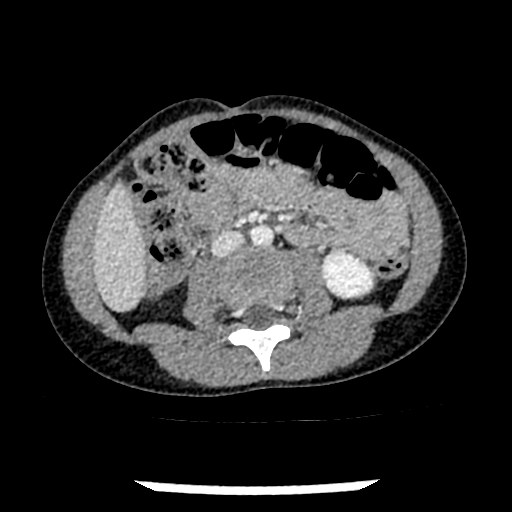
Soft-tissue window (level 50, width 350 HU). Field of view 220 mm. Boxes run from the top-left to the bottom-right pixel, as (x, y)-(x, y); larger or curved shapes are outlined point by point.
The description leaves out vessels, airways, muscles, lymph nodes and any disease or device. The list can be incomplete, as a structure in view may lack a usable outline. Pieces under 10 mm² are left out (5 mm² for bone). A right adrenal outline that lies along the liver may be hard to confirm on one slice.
Axial CT image, 5-year-old female, contrast-enhanced.
Outlined structures:
Liver: outline (118, 181) (127, 194) (145, 255) (144, 290) (136, 305) (127, 311) (116, 311) (107, 305) (98, 291) (93, 273) (98, 220) (109, 192)
Small intestine: outline (271, 159) (300, 168) (319, 185) (343, 190) (350, 198) (363, 202) (377, 202) (384, 192) (398, 189) (409, 209) (409, 247) (382, 255) (372, 263) (342, 247) (320, 244) (302, 251) (286, 239) (286, 225) (298, 223) (331, 231) (334, 224) (325, 214) (299, 204) (267, 204) (248, 208) (236, 216) (226, 230) (212, 238) (199, 221) (197, 200) (200, 194) (211, 189) (213, 172) (227, 167) (259, 169)
Large intestine: outline (237, 113) (259, 113) (314, 122) (357, 138) (385, 165) (396, 186) (393, 190) (384, 190) (377, 200) (366, 201) (348, 195) (341, 187) (323, 185) (304, 168) (277, 157) (269, 158) (259, 167) (229, 165) (213, 169) (209, 189) (196, 197) (196, 217) (211, 241) (210, 256) (197, 261) (168, 293) (147, 300) (146, 248) (128, 190) (128, 185) (135, 180) (133, 163) (147, 149) (182, 130); (375, 252)-(409, 280)
Left kidney: (322, 249)-(375, 298)
Skeleton: outline (276, 324) (281, 324) (288, 327) (290, 333) (287, 338) (280, 340) (273, 347) (269, 357) (269, 369) (265, 371) (262, 368) (259, 359) (250, 348) (243, 344) (235, 345) (228, 338) (233, 332) (242, 328) (260, 331)
Outer skin contour: outline (270, 96) (294, 96) (332, 108) (399, 144) (432, 172) (457, 213) (465, 239) (465, 276) (451, 311) (425, 342) (398, 361) (359, 377) (326, 385) (190, 397) (144, 391) (97, 373) (78, 359) (61, 340) (44, 302) (43, 254) (50, 229) (64, 201) (116, 146) (164, 108) (190, 99) (205, 99) (230, 108) (241, 108)